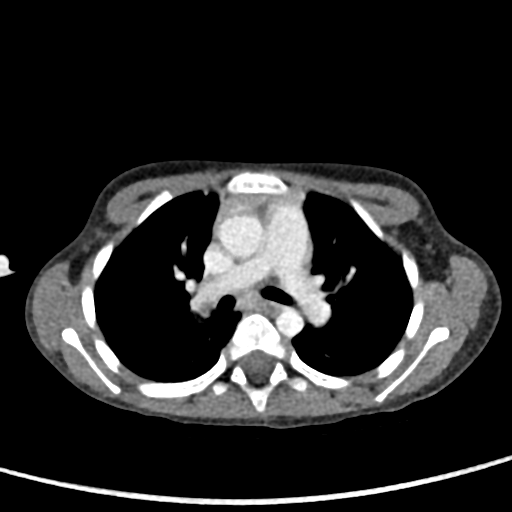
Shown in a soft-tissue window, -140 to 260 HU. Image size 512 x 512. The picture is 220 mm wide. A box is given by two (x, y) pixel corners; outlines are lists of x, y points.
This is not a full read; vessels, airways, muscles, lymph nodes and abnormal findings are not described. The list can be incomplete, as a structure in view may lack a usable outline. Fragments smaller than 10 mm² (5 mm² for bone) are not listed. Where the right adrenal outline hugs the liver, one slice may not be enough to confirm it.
Transverse CT slice, 3 y, male, with contrast.
Outlined structures:
Right lung at outline (194, 193) (204, 198) (215, 198) (209, 240) (201, 253) (202, 269) (199, 275) (189, 274) (174, 260) (171, 263) (173, 278) (183, 285) (187, 316) (199, 326) (205, 326) (216, 314) (236, 314) (238, 318) (231, 334) (217, 350) (217, 358) (206, 369) (181, 378) (155, 379) (129, 367) (112, 348) (96, 314) (96, 287) (112, 255) (135, 231) (169, 202) with a hole (187, 231) (190, 232) (188, 259) (182, 260) (167, 248) (178, 252) (179, 242). Thymus at outline (240, 195) (282, 196) (292, 200) (294, 203) (293, 205) (284, 205) (272, 201) (265, 201) (254, 206) (245, 204) (237, 205) (233, 207) (226, 215) (224, 215) (223, 207) (226, 200) (232, 196). Esophagus: outline (248, 290) (251, 290) (260, 299) (280, 308) (278, 314) (272, 318) (258, 310) (244, 310) (241, 304) (243, 296). The spinal canal is at (245, 354)-(271, 382). The left lung is at outline (312, 194) (332, 198) (350, 209) (399, 261) (411, 295) (411, 309) (399, 338) (377, 364) (356, 373) (321, 371) (307, 363) (293, 343) (305, 328) (321, 334) (334, 319) (334, 305) (341, 296) (370, 305) (364, 297) (344, 292) (358, 271) (352, 261) (344, 273) (339, 268) (337, 270) (337, 278) (331, 284) (327, 283) (326, 273) (316, 268) (318, 248) (307, 213). The bones are at outline (66, 328) (71, 328) (74, 330) (78, 336) (81, 346) (97, 368) (110, 382) (119, 388) (119, 391) (117, 393) (113, 392) (102, 380) (83, 354) (77, 348) (63, 339) (62, 332); (82, 287)-(94, 327); (93, 244)-(111, 277); (95, 340)-(118, 371); outline (166, 191) (171, 197) (154, 209) (140, 222) (138, 222) (138, 219) (146, 208) (158, 196); outline (222, 354) (225, 359) (224, 369) (204, 388) (197, 392) (177, 397) (154, 397) (146, 395) (140, 389) (140, 386) (143, 384) (180, 383) (194, 380) (209, 371) (218, 362); (228, 173)-(286, 193); (229, 368)-(245, 384); (230, 314)-(284, 359); outline (278, 363) (281, 365) (286, 376) (284, 379) (281, 379) (271, 387) (267, 393) (264, 407) (260, 411) (256, 408) (253, 403) (248, 390) (262, 391) (269, 388) (272, 385) (270, 378); outline (293, 351) (298, 358) (310, 368) (327, 376) (344, 380) (347, 382) (347, 384) (338, 388) (330, 388) (316, 384) (292, 365) (290, 358); outline (354, 202) (358, 204) (369, 215) (381, 232) (381, 236) (378, 235) (359, 214) (353, 204); outline (437, 327) (447, 328) (448, 336) (444, 340) (438, 341) (432, 345) (413, 369) (381, 401) (376, 400) (376, 397) (398, 379) (415, 361) (423, 350) (431, 332); (378, 349)-(403, 377); (404, 254)-(417, 287); (406, 302)-(423, 337). Skin surface at outline (182, 159) (340, 162) (384, 168) (405, 176) (423, 191) (445, 226) (491, 269) (499, 287) (501, 305) (489, 340) (460, 375) (433, 395) (396, 411) (323, 426) (266, 429) (183, 424) (120, 409) (88, 395) (66, 379) (32, 340) (25, 316) (28, 292) (43, 266) (79, 231) (96, 199) (114, 178) (144, 164).